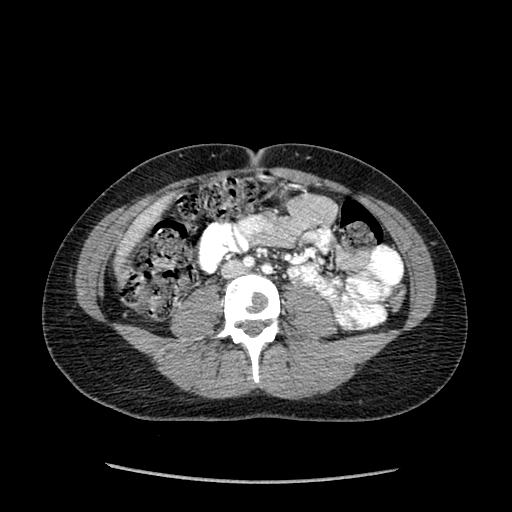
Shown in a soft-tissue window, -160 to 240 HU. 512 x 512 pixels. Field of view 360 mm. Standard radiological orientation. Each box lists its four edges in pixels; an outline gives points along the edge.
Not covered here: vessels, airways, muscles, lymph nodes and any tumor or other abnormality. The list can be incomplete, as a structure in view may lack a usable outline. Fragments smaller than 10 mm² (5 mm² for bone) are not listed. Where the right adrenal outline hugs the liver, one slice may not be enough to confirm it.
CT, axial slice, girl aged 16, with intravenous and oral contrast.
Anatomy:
- Liver: outline (175, 190) (179, 190) (179, 193) (137, 241) (125, 260) (121, 276) (117, 278) (114, 270) (115, 255) (118, 246) (127, 230) (135, 219) (149, 205) (162, 196)
- Large intestine: outline (250, 172) (262, 172) (275, 178) (269, 189) (273, 194) (285, 197) (284, 211) (254, 210) (234, 220) (215, 220) (208, 224) (195, 245) (200, 280) (179, 298) (168, 318) (153, 320) (126, 307) (117, 286) (137, 246) (176, 198) (186, 188) (200, 182); left=336, top=194, right=386, bottom=249; left=388, top=283, right=406, bottom=311
- Small intestine: outline (303, 193) (320, 195) (336, 203) (331, 230) (337, 245) (343, 250) (368, 251) (386, 245) (401, 258) (403, 275) (389, 288) (384, 302) (387, 315) (377, 325) (359, 330) (344, 329) (315, 289) (295, 285) (290, 280) (287, 273) (290, 266) (311, 261) (319, 266) (319, 274) (333, 280) (340, 289) (342, 287) (346, 275) (336, 266) (334, 252) (323, 254) (309, 242) (295, 248) (263, 245) (242, 253) (229, 251) (214, 273) (208, 274) (201, 269) (200, 243) (211, 224) (233, 223) (255, 213) (284, 217) (288, 214) (287, 202)
- Stomach: left=273, top=183, right=288, bottom=193
- Skeleton: outline (241, 276) (258, 276) (268, 280) (274, 285) (279, 296) (279, 312) (275, 317) (246, 319) (235, 324) (237, 328) (240, 328) (250, 337) (257, 336) (263, 329) (274, 323) (276, 326) (275, 336) (271, 341) (266, 342) (259, 352) (257, 360) (259, 379) (257, 381) (252, 376) (252, 362) (247, 348) (240, 342) (236, 343) (229, 335) (221, 335) (226, 323) (222, 302) (227, 286) with a hole (255, 292) (262, 293) (268, 301) (267, 305) (257, 314) (250, 313) (246, 309) (251, 304) (251, 297)
- Outer skin contour: outline (197, 144) (232, 144) (252, 149) (277, 144) (309, 144) (337, 150) (376, 168) (415, 201) (440, 233) (455, 261) (467, 310) (467, 334) (459, 363) (432, 397) (403, 413) (369, 421) (304, 421) (276, 417) (152, 421) (126, 415) (90, 399) (65, 377) (48, 351) (42, 328) (44, 289) (58, 248) (83, 212) (131, 169) (164, 152)